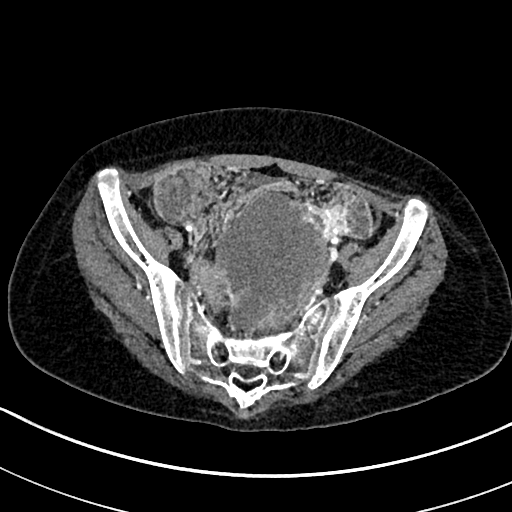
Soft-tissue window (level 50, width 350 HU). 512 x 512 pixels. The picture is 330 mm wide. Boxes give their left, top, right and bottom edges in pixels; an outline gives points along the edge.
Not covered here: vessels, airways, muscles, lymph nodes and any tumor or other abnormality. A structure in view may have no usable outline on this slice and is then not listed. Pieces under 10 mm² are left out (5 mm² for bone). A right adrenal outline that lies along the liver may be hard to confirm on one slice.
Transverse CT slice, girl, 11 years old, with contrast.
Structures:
Large bowel: outline (202, 259) (207, 261) (210, 265) (221, 285) (223, 297) (222, 306) (219, 313) (215, 313) (212, 310) (200, 282) (199, 266) (200, 261)
Uterus with cervix: outline (266, 192) (284, 194) (302, 204) (321, 209) (340, 205) (347, 215) (347, 228) (330, 240) (327, 276) (288, 326) (272, 333) (236, 331) (228, 323) (228, 287) (216, 263) (216, 244) (234, 218) (257, 196)
Bone: outline (106, 169) (114, 169) (118, 174) (122, 204) (137, 238) (157, 262) (169, 268) (178, 278) (173, 287) (173, 298) (180, 316) (177, 331) (182, 372) (176, 368) (166, 351) (148, 277) (120, 245) (109, 224) (98, 187) (99, 174); left=186, top=298, right=192, bottom=315; left=198, top=305, right=203, bottom=317; outline (232, 372) (236, 373) (244, 379) (253, 378) (263, 374) (267, 378) (262, 388) (263, 389) (274, 385) (292, 385) (289, 385) (281, 389) (270, 389) (262, 394) (253, 403) (241, 407) (238, 401) (233, 396) (231, 396) (223, 386) (217, 383) (212, 383) (203, 378) (206, 377) (211, 380) (218, 380) (229, 385) (230, 383) (228, 379) with a hole (234, 377) (246, 382) (261, 379) (262, 383) (259, 386) (245, 392) (232, 381); outline (324, 298) (329, 298) (331, 301) (329, 309) (327, 310) (323, 304) (318, 305) (306, 317) (301, 328) (304, 336) (298, 342) (297, 350) (280, 373) (271, 373) (266, 367) (254, 364) (249, 359) (243, 363) (232, 362) (221, 367) (211, 361) (207, 348) (210, 332) (207, 321) (225, 338) (257, 341) (287, 333) (293, 327) (298, 327) (307, 311) (306, 307) (308, 309) (312, 308); outline (412, 199) (423, 203) (427, 213) (412, 252) (404, 264) (365, 299) (339, 360) (319, 385) (314, 388) (309, 387) (308, 384) (318, 366) (322, 340) (341, 311) (340, 299) (335, 296) (350, 287) (361, 285) (385, 261) (399, 235) (405, 209); left=312, top=314, right=319, bottom=322
Body surface (skin): outline (238, 107) (288, 108) (337, 116) (384, 136) (441, 170) (472, 205) (510, 278) (511, 344) (504, 357) (479, 379) (413, 407) (334, 427) (260, 432) (231, 431) (127, 409) (74, 389) (33, 366) (18, 349) (10, 331) (8, 286) (26, 235) (69, 169) (94, 146) (134, 128) (185, 114)